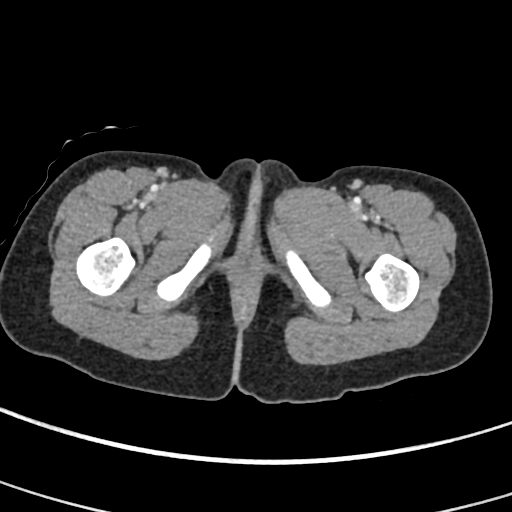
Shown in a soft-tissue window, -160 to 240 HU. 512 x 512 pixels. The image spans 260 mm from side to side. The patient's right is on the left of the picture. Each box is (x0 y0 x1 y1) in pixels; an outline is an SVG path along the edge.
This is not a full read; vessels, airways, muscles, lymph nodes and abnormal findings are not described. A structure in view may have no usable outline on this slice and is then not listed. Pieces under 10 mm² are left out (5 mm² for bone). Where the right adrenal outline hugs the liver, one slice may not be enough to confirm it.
CT, axial slice, female aged 5, contrast given.
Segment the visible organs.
| Label | Position |
|---|---|
| Upper right femur | outline M114 237H119L125 242L131 256L135 260V265L114 293L99 295L81 283L76 270L77 258L84 249L92 244Z |
| Upper left femur | (364 254 419 311) |
| Remaining bones | outline M203 244H205L210 249V253L207 261L202 268L175 299L167 300L161 297L157 291L158 285L169 276L182 270L194 253Z; outline M289 251H292L297 255L307 268L311 276L327 292L330 298L327 304L323 306H317L312 303L306 295L288 265L286 256Z |
| Body surface (skin) | outline M110 150L179 156L209 171L219 170L241 159H259L281 162L306 178H318L359 165L402 168L434 176L462 196L481 232L492 284L487 331L477 349L465 361L447 371L316 403H263L241 394L214 400L159 395L106 383L34 355L1 332V257L35 200L62 170L85 156Z |